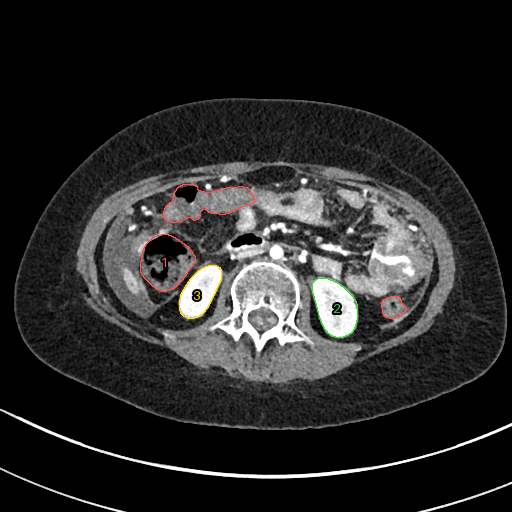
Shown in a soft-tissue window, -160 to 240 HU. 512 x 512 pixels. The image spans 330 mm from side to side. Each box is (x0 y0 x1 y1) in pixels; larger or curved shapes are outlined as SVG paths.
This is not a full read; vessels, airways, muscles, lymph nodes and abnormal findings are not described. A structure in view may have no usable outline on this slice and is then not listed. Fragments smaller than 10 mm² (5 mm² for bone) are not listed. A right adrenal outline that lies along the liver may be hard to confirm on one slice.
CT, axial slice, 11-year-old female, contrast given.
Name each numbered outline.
1: large bowel
2: left kidney
3: right kidney
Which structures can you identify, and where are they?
Vertebral canal: (250 309 275 330)
Liver: (123 268 139 294)
Duodenum: (226 230 266 251)
Small bowel: (237 207 255 229); (254 188 328 225); (312 255 341 274); outline M340 188L351 190L358 193L364 200L363 205L359 208L352 207L342 196L336 192Z; outline M378 203H383L387 213L404 226L412 238L413 246L423 253L426 262L425 273L414 286L405 291L392 290L380 296L353 291L346 283V277L349 275L368 277L370 275L368 263L374 244L377 238L388 232L387 226L376 223L372 219V208Z
Large bowel: (140 234 195 291); (163 184 255 222); (381 296 406 318)
Right kidney: (179 265 221 318)
Left kidney: (312 277 357 337)
Bone: outline M254 262L278 265L286 269L297 282L300 303L293 322L309 337L308 342L286 341L282 345L276 337H271L258 350L253 338L246 331L236 340L220 327L212 328L232 313L231 286L236 276Z with a hole M261 305L268 306L278 316V323L260 337L248 322L247 316L251 310Z
Body surface (skin): outline M218 98L310 100L364 110L407 128L443 157L467 188L483 219L495 251L509 308L510 320L503 346L484 373L443 395L374 419L317 429H239L183 423L148 413L58 373L31 351L16 322L14 287L30 236L52 197L95 150L127 126L160 110Z